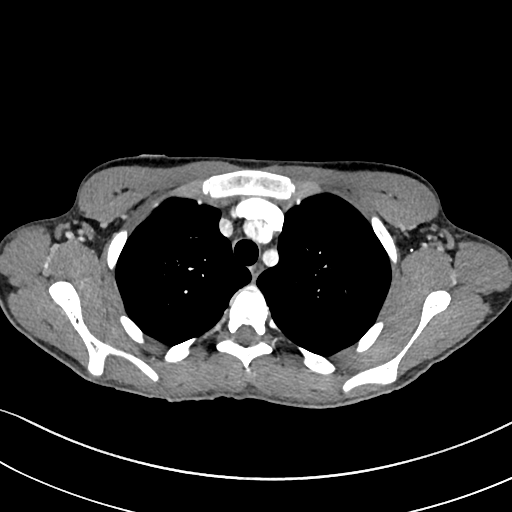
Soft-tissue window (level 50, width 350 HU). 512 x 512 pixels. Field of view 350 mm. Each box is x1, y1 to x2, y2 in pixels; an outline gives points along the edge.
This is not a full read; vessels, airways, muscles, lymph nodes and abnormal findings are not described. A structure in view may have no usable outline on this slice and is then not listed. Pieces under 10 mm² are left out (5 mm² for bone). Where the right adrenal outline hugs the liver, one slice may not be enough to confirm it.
CT, axial slice, 16-year-old male, contrast given.
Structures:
Right lung: outline [170, 198, 192, 200, 198, 206, 218, 210, 217, 228, 229, 241, 234, 258, 249, 271, 250, 276, 232, 294, 221, 316, 208, 329, 172, 345, 145, 333, 131, 319, 116, 280, 118, 259, 128, 239]; about 62.0 cm² on this slice. The spinal canal is at x1=235 y1=325 x2=255 y2=345. Esophagus: x1=250 y1=262 x2=264 y2=282. The left lung is at outline [318, 194, 337, 196, 367, 221, 387, 255, 391, 271, 389, 287, 371, 326, 356, 341, 329, 355, 310, 351, 289, 338, 276, 324, 258, 286, 258, 277, 280, 259, 278, 239, 286, 213]; about 69.9 cm² on this slice. The skeleton is at outline [59, 281, 69, 283, 78, 295, 82, 321, 88, 331, 102, 343, 141, 360, 155, 372, 157, 375, 156, 380, 153, 380, 126, 357, 115, 353, 108, 353, 105, 356, 103, 369, 100, 374, 93, 374, 89, 370, 89, 353, 84, 341, 67, 314, 49, 293, 49, 288]; outline [120, 232, 126, 233, 126, 239, 117, 256, 115, 263, 112, 267, 110, 267, 108, 265, 107, 259, 108, 250, 112, 240]; outline [122, 316, 128, 318, 140, 330, 142, 338, 141, 342, 138, 342, 133, 339, 125, 330, 120, 320]; outline [191, 339, 193, 339, 193, 341, 189, 345, 188, 353, 185, 357, 176, 362, 170, 362, 166, 360, 165, 356, 173, 346]; x1=202 y1=170 x2=294 y2=198; outline [225, 340, 229, 340, 244, 348, 255, 346, 262, 342, 267, 344, 271, 348, 271, 351, 269, 353, 263, 353, 254, 357, 246, 367, 238, 357, 230, 353, 220, 351, 217, 348, 217, 345]; x1=228 y1=286 x2=267 y2=335; outline [300, 348, 323, 357, 333, 366, 334, 369, 327, 374, 316, 372, 310, 369, 304, 362, 305, 356]; outline [439, 290, 446, 292, 450, 296, 450, 301, 444, 310, 435, 314, 428, 321, 406, 350, 397, 365, 395, 379, 388, 383, 363, 383, 354, 386, 347, 391, 344, 390, 343, 386, 349, 379, 366, 370, 385, 364, 393, 359, 407, 345, 419, 325, 425, 299, 432, 292]; outline [379, 322, 382, 324, 382, 327, 373, 343, 367, 349, 363, 351, 358, 351, 357, 349, 361, 338, 370, 328]; outline [373, 218, 379, 220, 392, 239, 396, 253, 395, 261, 391, 258, 374, 231, 372, 226]. Outer skin contour at outline [146, 154, 255, 160, 357, 160, 410, 170, 431, 185, 445, 214, 454, 224, 510, 254, 510, 305, 464, 345, 408, 384, 338, 407, 314, 409, 234, 397, 170, 401, 89, 381, 36, 345, 1, 313, 0, 240, 24, 224, 51, 218, 67, 210, 84, 178, 101, 164].